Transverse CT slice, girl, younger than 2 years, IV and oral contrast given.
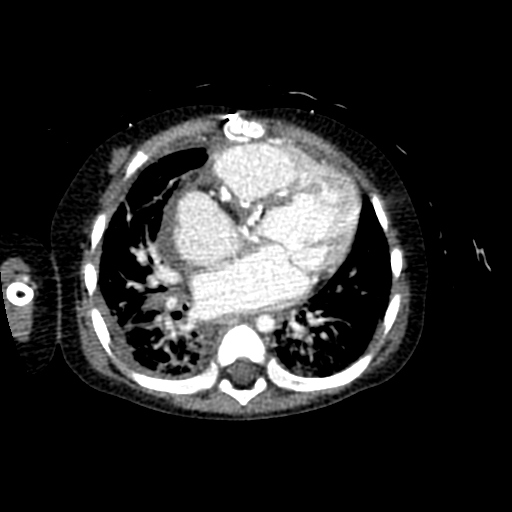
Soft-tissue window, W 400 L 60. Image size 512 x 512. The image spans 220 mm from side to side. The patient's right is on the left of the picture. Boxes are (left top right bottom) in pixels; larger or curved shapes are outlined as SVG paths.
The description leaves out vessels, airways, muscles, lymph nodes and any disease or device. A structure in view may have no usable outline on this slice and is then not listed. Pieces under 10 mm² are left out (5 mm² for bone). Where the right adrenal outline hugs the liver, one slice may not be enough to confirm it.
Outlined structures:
The right lung is at outline M190 146L205 147L208 158L169 208L152 251L153 263L148 276L158 289L153 295L157 324L169 336L192 338L198 345V357L189 369L178 375H168L146 369L133 359L100 297L98 262L108 221L136 174L156 158Z. Right nipple region at (106 144 131 174). The heart is at outline M254 141L293 144L349 172L360 193L353 237L337 269L328 278L315 281L302 299L276 309L199 319L193 313L187 266L171 239L174 205L183 190L210 171L219 151L234 144Z. Esophagus at (213 316 255 333). Spinal canal at (228 358 256 384). Left lung: outline M365 200L371 204L388 245L391 272L388 301L363 352L344 367L323 372L314 362L312 330L323 319L311 309L310 300L347 257Z. Bones at (6 282 33 305); (84 264 96 293); (91 215 105 248); (91 309 110 354); (127 151 147 176); outline M212 363L216 366L217 371L213 383L209 387L201 388L191 393H172L168 391L151 389L141 385L132 375L133 373H135L152 378L184 380L200 376L206 373L210 370Z; (218 324 264 365); (219 378 265 404); (224 120 263 142); outline M366 356H370V359L365 368L357 376L342 385L324 389L301 391L281 386L273 381L268 373V364L273 359L283 370L295 376L303 378H325L346 370Z; (372 196 387 228); (384 295 399 332); (391 249 401 276). Skin surface: outline M190 104L239 108L294 106L313 110L358 131L376 144L392 162L409 193L423 231L428 285L418 342L405 364L390 378L311 411L267 419L230 421L183 417L149 409L90 386L61 363L35 367L23 358L1 305L4 301L0 276L1 235H40L45 232L68 185L100 143L146 116Z.